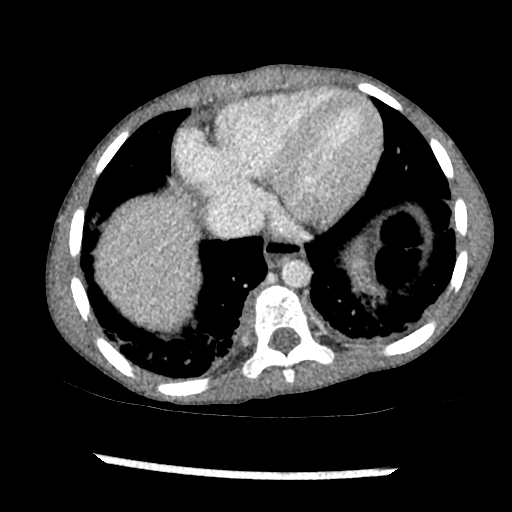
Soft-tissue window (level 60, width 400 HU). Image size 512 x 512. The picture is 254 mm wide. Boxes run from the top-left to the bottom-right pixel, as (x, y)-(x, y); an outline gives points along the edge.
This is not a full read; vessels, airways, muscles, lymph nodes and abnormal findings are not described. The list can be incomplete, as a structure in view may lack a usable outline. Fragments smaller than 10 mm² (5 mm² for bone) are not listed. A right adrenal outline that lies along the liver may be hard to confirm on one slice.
Pediatric CT, axial slice, boy aged 9, contrast-enhanced.
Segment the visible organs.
- Right lung: outline (185, 108) (189, 114) (176, 127) (171, 138) (165, 183) (154, 191) (129, 197) (100, 223) (96, 223) (97, 212) (91, 219) (89, 227) (99, 231) (95, 246) (89, 252) (93, 257) (93, 281) (127, 321) (167, 342) (174, 338) (182, 339) (183, 329) (189, 326) (194, 330) (198, 323) (194, 311) (204, 283) (199, 255) (203, 240) (227, 241) (259, 236) (263, 241) (267, 272) (245, 296) (237, 318) (239, 323) (231, 334) (231, 345) (226, 353) (215, 355) (200, 375) (170, 377) (132, 362) (121, 351) (123, 345) (131, 342) (115, 333) (113, 338) (105, 333) (90, 303) (80, 257) (84, 217) (96, 181) (108, 163) (145, 122) (165, 112)
- Liver: outline (170, 181) (185, 191) (203, 227) (204, 233) (197, 243) (202, 284) (184, 327) (174, 335) (161, 335) (138, 325) (116, 308) (96, 280) (93, 256) (104, 225) (116, 208) (135, 196) (159, 192)
- Heart: outline (322, 84) (335, 84) (361, 93) (374, 106) (381, 120) (381, 152) (359, 198) (328, 228) (304, 241) (259, 233) (229, 237) (210, 234) (191, 195) (170, 172) (172, 142) (180, 125) (194, 112) (222, 100)
- Esophagus: (263, 237)-(304, 267)
- Spinal canal: (270, 327)-(297, 351)
- Left lung: outline (374, 99) (402, 114) (418, 130) (447, 181) (449, 197) (443, 201) (450, 210) (447, 229) (453, 232) (455, 239) (455, 262) (445, 288) (416, 321) (407, 321) (403, 330) (392, 331) (388, 335) (350, 337) (333, 327) (312, 304) (310, 283) (314, 270) (306, 255) (305, 244) (331, 228) (366, 193) (384, 151) (384, 124) with a hole (414, 199) (425, 209) (432, 224) (435, 234) (432, 254) (416, 284) (404, 296) (388, 299) (385, 305) (379, 305) (375, 318) (365, 311) (349, 290) (345, 271) (336, 266) (337, 252) (374, 215) (392, 205)
- Stomach: outline (364, 232) (366, 232) (367, 234) (366, 257) (369, 275) (375, 290) (375, 293) (373, 295) (364, 294) (354, 287) (340, 261) (340, 254) (342, 250) (353, 239)
- Large intestine: outline (413, 200) (424, 209) (431, 224) (431, 254) (423, 272) (409, 291) (396, 298) (383, 297) (378, 292) (369, 263) (369, 221) (392, 206)
- Skeleton: (69, 209)-(83, 255); outline (73, 278) (77, 278) (79, 280) (84, 289) (88, 301) (89, 310) (86, 319) (82, 317) (73, 299) (71, 291) (71, 281); outline (123, 132) (127, 132) (125, 139) (109, 161) (97, 173) (96, 167) (103, 153) (109, 145); outline (99, 338) (106, 341) (126, 360) (131, 368) (132, 376) (128, 376) (122, 373) (107, 360) (97, 345) (97, 341); (158, 379)-(207, 396); outline (272, 286) (284, 287) (295, 294) (312, 339) (333, 354) (329, 363) (304, 359) (286, 366) (266, 366) (255, 377) (249, 377) (244, 373) (244, 365) (253, 357) (258, 343) (255, 327) (256, 300) (265, 289) with a hole (281, 326) (292, 327) (301, 338) (301, 342) (286, 357) (267, 345) (273, 330); (284, 369)-(293, 382); outline (362, 83) (370, 84) (385, 92) (391, 96) (400, 105) (401, 108) (400, 109) (393, 107) (379, 98) (362, 91) (359, 88) (359, 85); outline (429, 323) (433, 323) (434, 328) (431, 335) (423, 343) (404, 353) (385, 353) (385, 349) (387, 346); outline (432, 139) (436, 140) (446, 151) (453, 170) (453, 174) (451, 177) (447, 176) (440, 166) (430, 144); (451, 251)-(467, 290); (454, 199)-(467, 234)
- Outer skin contour: outline (273, 64) (325, 66) (360, 72) (383, 83) (432, 119) (458, 148) (487, 200) (493, 224) (493, 244) (487, 265) (469, 301) (447, 332) (426, 351) (397, 367) (311, 391) (231, 405) (175, 405) (140, 396) (83, 358) (63, 338) (52, 319) (46, 297) (46, 259) (58, 212) (91, 153) (134, 111) (198, 78)